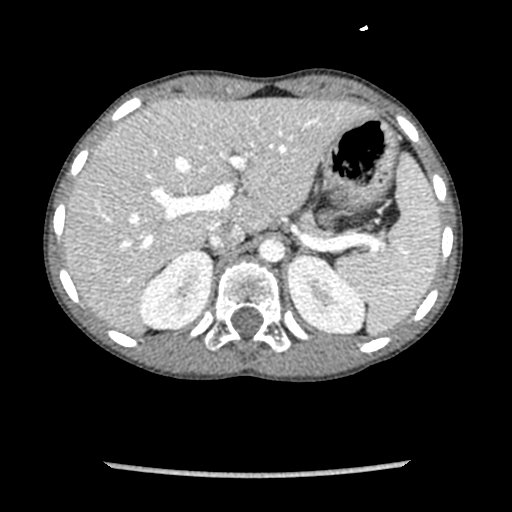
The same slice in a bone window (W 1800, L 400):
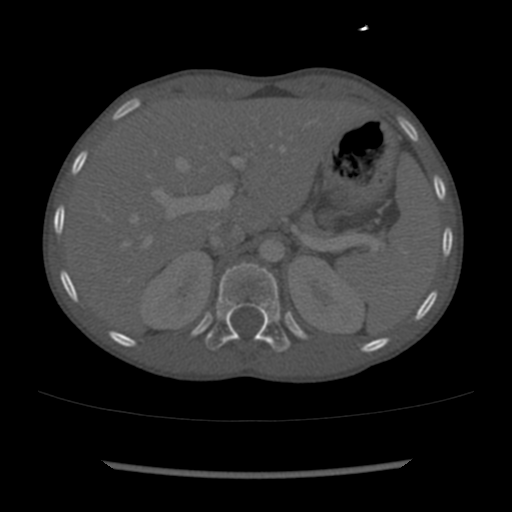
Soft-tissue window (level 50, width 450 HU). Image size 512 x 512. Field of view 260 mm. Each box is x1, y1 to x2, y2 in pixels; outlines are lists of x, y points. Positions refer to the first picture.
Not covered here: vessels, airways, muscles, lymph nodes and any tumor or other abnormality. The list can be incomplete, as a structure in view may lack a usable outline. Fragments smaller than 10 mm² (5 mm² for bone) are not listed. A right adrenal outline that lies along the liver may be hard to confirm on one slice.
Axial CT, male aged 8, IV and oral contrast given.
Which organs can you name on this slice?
Spinal canal, liver, spleen, stomach, pancreas, large intestine, right kidney and left kidney.
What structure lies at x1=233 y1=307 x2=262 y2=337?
Spinal canal.
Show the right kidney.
Outline [195, 250, 205, 252, 212, 261, 211, 288, 204, 309, 194, 321, 181, 327, 169, 329, 149, 327, 138, 314, 145, 286, 177, 258].
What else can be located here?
Liver: outline [180, 95, 234, 100, 350, 97, 370, 102, 377, 108, 375, 112, 344, 126, 328, 140, 309, 191, 292, 212, 258, 231, 235, 222, 225, 236, 211, 236, 203, 245, 182, 251, 159, 267, 142, 285, 137, 297, 136, 317, 142, 330, 130, 333, 97, 316, 76, 285, 65, 247, 68, 203, 77, 179, 98, 144, 111, 130, 146, 104]
Spleen: outline [404, 154, 420, 170, 433, 194, 439, 232, 436, 266, 431, 283, 418, 302, 397, 322, 371, 334, 366, 328, 369, 305, 340, 276, 337, 263, 347, 256, 380, 252, 389, 245, 389, 233, 402, 214, 397, 189]
Stomach: outline [373, 115, 386, 120, 399, 138, 395, 175, 389, 191, 379, 203, 364, 211, 352, 213, 333, 201, 332, 189, 321, 172, 320, 163, 330, 142, 340, 131]
Pancreas: x1=300 y1=214 x2=325 y2=238
Large intestine: x1=317 y1=209 x2=335 y2=225
Left kidney: outline [306, 256, 323, 260, 364, 302, 363, 319, 357, 331, 344, 334, 320, 330, 312, 326, 300, 313, 290, 295, 288, 267, 294, 259]
Skeleton: x1=53 y1=204 x2=65 y2=236; x1=59 y1=270 x2=78 y2=302; x1=71 y1=150 x2=87 y2=175; x1=108 y1=330 x2=135 y2=347; x1=112 y1=97 x2=140 y2=120; outline [242, 262, 265, 268, 275, 280, 280, 307, 278, 327, 290, 343, 282, 351, 277, 351, 263, 340, 254, 339, 263, 323, 263, 316, 252, 305, 243, 305, 235, 309, 230, 316, 231, 325, 237, 332, 238, 339, 228, 340, 211, 349, 210, 339, 215, 327, 213, 322, 201, 333, 191, 334, 207, 311, 212, 316, 216, 313, 219, 283, 226, 269]; x1=284 y1=311 x2=306 y2=338; x1=360 y1=337 x2=389 y2=352; x1=397 y1=116 x2=418 y2=141; x1=413 y1=290 x2=437 y2=320; x1=433 y1=175 x2=446 y2=200; x1=443 y1=227 x2=453 y2=257
Outer skin contour: outline [313, 68, 353, 74, 392, 95, 416, 117, 447, 167, 461, 213, 462, 251, 455, 289, 437, 321, 417, 341, 388, 359, 351, 375, 313, 382, 255, 377, 173, 378, 124, 361, 91, 340, 58, 303, 48, 281, 43, 250, 44, 221, 52, 188, 68, 154, 83, 133, 122, 94, 169, 74, 187, 70, 218, 70, 249, 76, 273, 76]